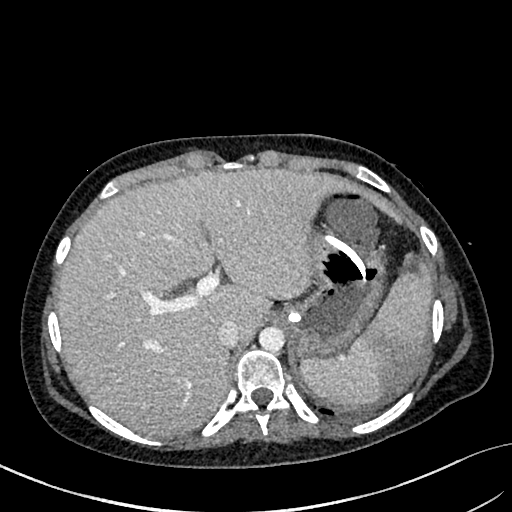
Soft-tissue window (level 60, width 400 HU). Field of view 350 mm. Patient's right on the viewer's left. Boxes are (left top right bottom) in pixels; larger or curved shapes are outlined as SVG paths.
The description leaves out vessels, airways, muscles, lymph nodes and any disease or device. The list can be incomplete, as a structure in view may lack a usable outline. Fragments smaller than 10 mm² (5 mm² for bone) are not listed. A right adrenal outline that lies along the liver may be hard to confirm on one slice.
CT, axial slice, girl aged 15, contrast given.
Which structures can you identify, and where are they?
[{"structure": "liver", "location": ["outline M243 169L297 170L341 176L366 190L400 220L351 190L325 197L315 209L308 229L310 275L307 286L298 295L276 299L256 326L231 349L225 389L213 414L193 431L175 437H157L133 431L96 409L77 389L66 368L57 283L74 238L95 212L124 191L189 174Z"], "area": "about 237.8 cm² on this slice"},
{"structure": "spinal canal", "location": ["(251 387 272 404)"]},
{"structure": "esophagus", "location": ["(266 308 301 326)"], "area": "about 2.4 cm² on this slice"},
{"structure": "stomach", "location": ["outline M313 226L365 249L380 248L388 259L389 276L376 313L344 354L297 359L289 333L291 327L303 319L293 306L307 299L316 288L310 249Z"], "area": "about 40.3 cm² on this slice"},
{"structure": "spleen", "location": ["outline M410 252L425 264L430 296L425 342L413 380L394 400L374 409H347L324 400L305 382L300 372V361L346 355L380 309L399 275L405 256Z"], "area": "about 46.8 cm² on this slice"},
{"structure": "large intestine", "location": ["(324 192 380 248)"], "area": "about 10.9 cm² on this slice"},
{"structure": "skeleton", "location": ["(48 312 61 350)", "(56 237 70 263)", "outline M91 406L111 420L141 438L153 442H158L159 444L155 445L142 443L128 439L115 433L101 424L93 416L90 411Z", "(101 183 117 197)", "outline M253 350L271 353L279 362L284 380L281 395L288 403V406L269 410L267 406L273 399V392L268 387L261 385L250 394L251 399L257 406L256 409L237 410L220 428L205 436L202 433L204 428L227 400L230 391H235V397L233 401L226 404L225 409L227 411L232 410L242 397V392L238 386V364L245 354Z", "(224 164 240 167)", "(256 414 268 434)", "outline M289 384L293 386L303 402L317 418L316 422H309L303 419L298 414L286 393V389Z", "outline M407 394H411V400L409 404L399 415L392 420L372 431L364 433H358L354 431L353 429L356 426L364 424L379 417L392 408Z", "outline M360 167L365 168L375 174L386 184L389 190L385 191L380 189L358 177V169Z", "(420 227 437 253)", "(432 300 443 341)"]},
{"structure": "outer skin contour", "location": ["outline M295 133L336 138L370 150L402 171L438 210L461 244L485 303L493 344L491 371L485 383L476 392L423 423L363 449L319 461L274 467L186 469L147 465L98 453L53 429L36 407L26 383L20 351V322L26 288L40 246L74 189L105 161L145 144L196 136Z"]}]